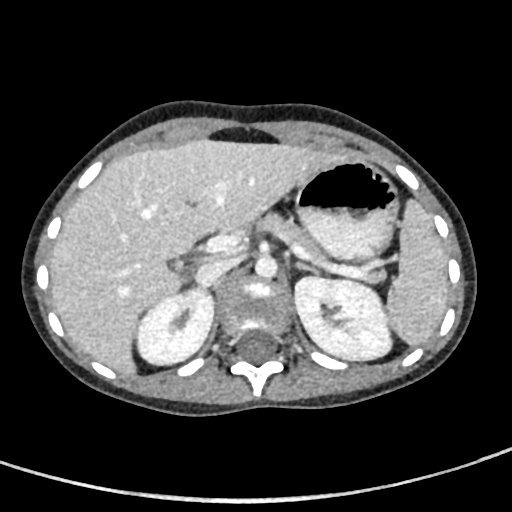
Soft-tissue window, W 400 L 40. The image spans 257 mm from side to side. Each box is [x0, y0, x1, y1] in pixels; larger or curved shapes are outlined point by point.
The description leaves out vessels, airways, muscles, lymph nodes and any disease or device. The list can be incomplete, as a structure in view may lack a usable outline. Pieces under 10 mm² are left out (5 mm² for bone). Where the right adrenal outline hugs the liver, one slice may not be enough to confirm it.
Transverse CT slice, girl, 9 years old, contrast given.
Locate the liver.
Outline 198,140 293,146 341,154 345,158 310,171 251,222 204,235 186,252 167,257 164,263 180,278 181,286 143,311 135,321 131,341 135,372 114,369 79,348 60,323 49,279 54,240 69,208 109,162 135,152.
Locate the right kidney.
Outline 195,288 208,291 213,301 211,325 203,343 196,352 181,361 165,365 147,362 140,355 136,343 140,320 151,308 166,298.
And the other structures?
- Vertebral canal: [235, 326, 278, 364]
- Gallbladder: [166, 254, 197, 281]
- Spleen: outline 409,198 417,201 427,212 443,242 448,262 448,293 441,321 434,333 418,345 406,342 394,332 384,309 391,284 400,272 400,227
- Stomach: outline 345,160 369,162 394,184 398,193 398,218 393,238 387,249 370,261 345,261 326,252 309,235 296,211 296,196 306,177 327,164
- Pancreas: outline 266,217 279,217 297,224 302,228 310,239 329,257 320,257 314,254 285,231 279,229 263,229 257,227 256,223 259,220; [367, 271, 387, 283]
- Small bowel: [265, 205, 282, 217]
- Left adrenal: [295, 262, 320, 273]
- Left kidney: outline 305,276 350,279 372,289 383,308 391,340 390,349 383,355 365,360 343,359 321,349 305,330 296,308 295,286
- Bone: [37, 265, 48, 288]; [47, 217, 60, 238]; [48, 313, 63, 335]; [78, 162, 101, 188]; [92, 362, 115, 378]; [178, 358, 203, 376]; outline 239,361 244,361 256,368 260,367 268,361 278,361 283,367 280,371 271,373 265,379 259,395 255,395 253,393 254,389 252,383 249,379 244,374 235,374 231,370 231,367; [242, 320, 258, 328]; [245, 285, 269, 295]; [311, 352, 346, 369]; [396, 165, 418, 189]; [402, 349, 422, 366]; [434, 215, 448, 237]; [440, 309, 454, 335]; [449, 259, 459, 282]
- Body surface (skin): outline 181,100 323,106 367,124 413,157 455,204 466,226 475,259 473,310 461,339 449,356 433,371 409,385 348,405 318,409 258,408 208,416 175,415 134,405 93,389 65,369 36,331 23,298 22,260 34,220 61,179 107,134 140,112